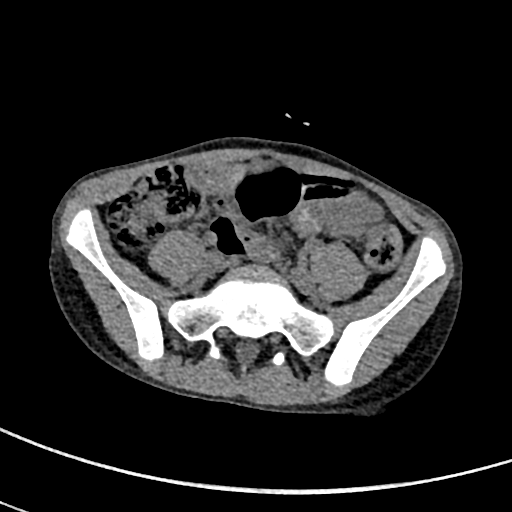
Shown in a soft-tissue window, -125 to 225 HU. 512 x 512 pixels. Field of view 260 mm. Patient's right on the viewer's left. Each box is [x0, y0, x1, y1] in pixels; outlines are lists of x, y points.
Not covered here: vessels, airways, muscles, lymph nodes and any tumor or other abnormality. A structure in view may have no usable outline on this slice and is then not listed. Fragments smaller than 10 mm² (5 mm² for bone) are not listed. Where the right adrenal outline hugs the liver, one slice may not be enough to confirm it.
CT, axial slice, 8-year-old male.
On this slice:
| Structure | Location |
|---|---|
| Small intestine | outline 253,157 268,157 277,161 279,165 248,172 235,182 231,194 242,222 238,224 227,214 215,211 206,194 193,185 189,175 188,164 214,161 244,161; outline 301,171 356,181 381,205 385,220 370,225 360,244 324,234 299,238 287,217 299,207 304,196; about 18.7 cm² on this slice |
| Large intestine | outline 174,161 185,165 191,185 203,194 201,211 170,226 145,249 124,251 116,244 106,225 105,210 108,203 134,184 149,167; outline 220,215 227,216 236,225 257,230 270,237 281,250 281,260 275,264 268,264 243,258 232,259 223,256 214,245 211,233 207,227 213,219; outline 284,166 296,169 301,177 302,195 298,205 287,215 265,217 254,224 247,224 242,219 234,199 233,193 236,185 251,173; outline 381,223 394,223 397,225 403,239 403,253 401,259 398,265 388,273 376,273 371,271 362,262 366,234 371,227; about 32.8 cm² on this slice |
| Skeleton | outline 82,210 88,210 91,215 101,253 110,269 131,290 154,303 162,337 162,354 159,357 147,359 140,355 136,331 120,293 111,281 66,239 72,221; outline 230,281 269,283 285,288 297,304 327,318 332,325 332,334 323,345 304,355 280,331 252,337 220,325 211,333 219,353 217,358 213,357 210,354 212,344 206,339 186,338 171,323 168,312 176,302 203,298; [273, 353, 283, 364]; outline 424,238 431,239 439,248 445,266 444,272 412,297 379,329 361,354 350,381 340,385 333,383 326,377 325,370 343,331 351,322 370,317 381,311 398,296 413,271 |
| Outer skin contour | outline 231,136 294,142 322,150 427,205 450,227 462,260 462,290 455,323 432,369 395,403 362,414 317,415 270,412 186,397 142,383 114,369 91,352 66,321 50,280 49,252 53,216 67,190 81,177 96,170 154,158 193,144 |